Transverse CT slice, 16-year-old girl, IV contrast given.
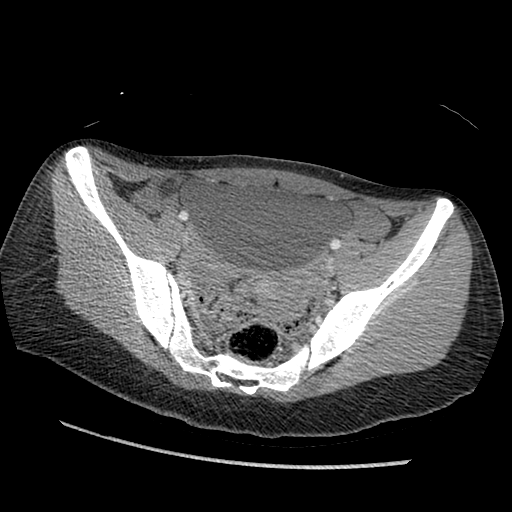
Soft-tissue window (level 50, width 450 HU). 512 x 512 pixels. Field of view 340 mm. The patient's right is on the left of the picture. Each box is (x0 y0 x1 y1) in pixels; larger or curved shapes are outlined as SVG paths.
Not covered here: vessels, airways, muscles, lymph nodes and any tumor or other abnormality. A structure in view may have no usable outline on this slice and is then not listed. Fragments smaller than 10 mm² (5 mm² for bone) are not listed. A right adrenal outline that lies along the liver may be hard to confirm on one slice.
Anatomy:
| Structure | Location |
|---|---|
| Urinary bladder | outline M192 180L227 186L274 188L338 202L348 208L351 222L302 267L277 274L253 271L221 259L203 242L181 197L184 185Z |
| Small intestine | outline M199 264L223 265L247 275L257 296L259 308L257 317L248 318L215 336L210 335L200 320L192 287V274Z; outline M314 291L320 292L323 295V301L319 310L311 322L304 329L295 336L287 338L282 334L277 321L279 319L289 318L293 316L300 309L311 293Z |
| Rectum | (226 319 282 363) |
| Uterus and cervix | (256 276 296 308) |
| Skeleton | outline M79 146L87 150L98 197L127 247L141 258L159 262L176 282L195 349L205 358L228 355L244 364L262 368L277 367L303 347L309 348L319 325L347 293L381 285L408 256L440 198L447 199L453 210L425 261L377 305L347 349L311 369H308V358L297 382L285 391L259 386L248 394L240 386H257L260 382L257 379H241L216 371L217 378L230 385L214 386L208 375L186 371L170 348H165L142 323L134 303L135 294L126 257L114 237L88 209L69 174L65 155Z |
| Outer skin contour | outline M81 138L104 140L163 157L247 154L295 160L333 168L379 184L430 188L456 197L467 207L481 230L497 277L503 309L495 344L479 379L468 393L443 409L422 417L392 421L341 437L263 439L199 429L157 415L95 387L48 359L24 351L14 338L1 296V240L44 161L62 145Z |